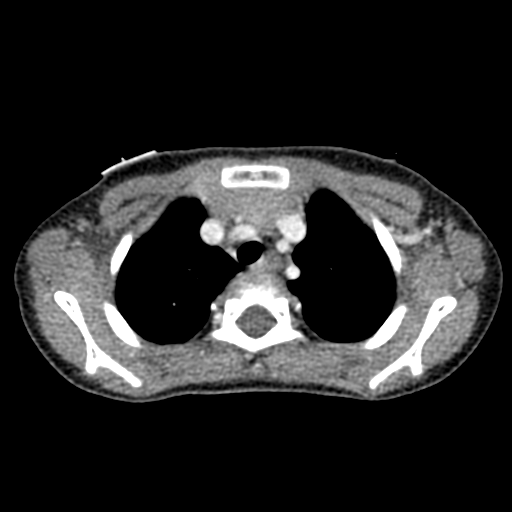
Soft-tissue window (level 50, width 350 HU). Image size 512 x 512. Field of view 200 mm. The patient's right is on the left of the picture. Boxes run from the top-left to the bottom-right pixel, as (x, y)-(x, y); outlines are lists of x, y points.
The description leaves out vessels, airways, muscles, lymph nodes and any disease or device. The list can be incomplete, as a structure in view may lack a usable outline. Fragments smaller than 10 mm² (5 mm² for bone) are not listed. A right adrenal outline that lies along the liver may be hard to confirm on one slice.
Axial CT image, male, younger than 2 years, with intravenous and oral contrast.
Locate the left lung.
Outline (321, 192) (329, 192) (340, 199) (374, 235) (393, 276) (394, 298) (387, 316) (370, 335) (353, 341) (335, 341) (316, 332) (304, 317) (301, 300) (289, 287) (289, 282) (296, 280) (302, 272) (293, 254) (308, 234) (308, 206) (313, 196).
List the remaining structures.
Right lung: outline (189, 200) (198, 201) (204, 211) (198, 230) (204, 244) (221, 249) (238, 263) (238, 250) (248, 242) (257, 242) (261, 252) (250, 263) (239, 265) (240, 269) (209, 303) (207, 317) (197, 331) (182, 341) (160, 343) (142, 336) (126, 320) (118, 306) (117, 281) (134, 244) (157, 224) (171, 205)
Thymus: (210, 188)-(296, 215)
Spinal canal: (238, 305)-(274, 338)
Esophagus: (255, 254)-(281, 272)
Bones: outline (57, 291) (63, 291) (71, 294) (77, 300) (83, 320) (95, 344) (104, 353) (137, 378) (140, 381) (138, 386) (132, 385) (121, 375) (108, 367) (100, 365) (93, 373) (86, 370) (87, 350) (84, 336) (74, 321) (54, 299) (54, 294); (104, 303)-(139, 346); (111, 234)-(131, 273); outline (259, 286) (266, 289) (270, 287) (275, 291) (273, 294) (275, 298) (283, 297) (287, 300) (290, 326) (300, 336) (254, 351) (214, 337) (213, 332) (222, 326) (226, 301) (233, 298) (239, 299) (242, 296) (241, 290); (221, 165)-(289, 188); outline (400, 306) (404, 306) (406, 309) (394, 333) (385, 342) (377, 347) (370, 349) (365, 347) (366, 343) (376, 334) (394, 310); outline (444, 296) (454, 298) (456, 304) (450, 312) (439, 320) (433, 331) (423, 343) (420, 352) (421, 371) (415, 375) (412, 373) (411, 368) (408, 365) (403, 365) (390, 373) (375, 387) (370, 387) (369, 383) (372, 378) (398, 359) (413, 345) (420, 334) (432, 304) (436, 299); (373, 219)-(401, 271)
Skin surface: outline (292, 144) (342, 146) (395, 160) (452, 197) (478, 223) (499, 258) (501, 293) (487, 331) (460, 366) (429, 387) (382, 400) (251, 392) (189, 395) (148, 402) (120, 401) (90, 393) (72, 384) (53, 368) (26, 329) (15, 289) (15, 266) (20, 251) (43, 220) (109, 168) (139, 154) (202, 146)